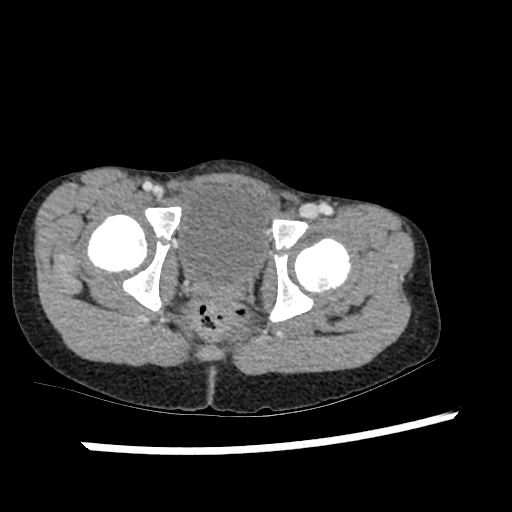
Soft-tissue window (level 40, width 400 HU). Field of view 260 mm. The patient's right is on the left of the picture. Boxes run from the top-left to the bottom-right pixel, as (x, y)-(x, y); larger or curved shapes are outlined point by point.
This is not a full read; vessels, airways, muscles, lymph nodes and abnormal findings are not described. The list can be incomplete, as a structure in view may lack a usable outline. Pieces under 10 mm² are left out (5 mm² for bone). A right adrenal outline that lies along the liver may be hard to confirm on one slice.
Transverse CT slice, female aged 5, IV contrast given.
Anatomy:
Right femoral head: outline (115, 214) (125, 215) (138, 223) (143, 231) (146, 243) (146, 253) (141, 262) (123, 272) (102, 269) (90, 261) (86, 254) (89, 239) (96, 227) (103, 219)
Urinary bladder: outline (197, 183) (252, 186) (270, 192) (277, 200) (277, 208) (268, 220) (268, 246) (263, 263) (256, 273) (242, 281) (213, 285) (191, 279) (184, 273) (179, 241) (183, 216) (180, 192)
Rectum: (180, 298)-(252, 343)
Uterus and cervix: (190, 281)-(251, 303)
Left femoral head: (295, 238)-(350, 292)
Other bones: outline (158, 242) (163, 246) (168, 244) (169, 247) (161, 265) (158, 283) (158, 295) (161, 304) (159, 308) (154, 311) (140, 303) (131, 294) (128, 293) (123, 288) (123, 283) (125, 280) (135, 276) (149, 266) (155, 256); (145, 207)-(181, 239); outline (275, 255) (278, 257) (284, 255) (287, 256) (286, 269) (288, 278) (304, 295) (313, 301) (311, 307) (308, 310) (279, 321) (272, 321) (270, 319) (270, 315) (276, 303) (278, 288) (277, 269) (274, 259); (272, 219)-(307, 249)
Outer skin contour: outline (213, 160) (245, 162) (299, 190) (376, 204) (413, 223) (427, 244) (439, 312) (439, 336) (432, 352) (417, 365) (368, 391) (302, 411) (251, 415) (211, 410) (181, 413) (140, 409) (87, 389) (48, 366) (33, 350) (18, 323) (11, 286) (14, 237) (22, 212) (34, 194) (59, 176) (90, 168) (116, 166) (171, 171)